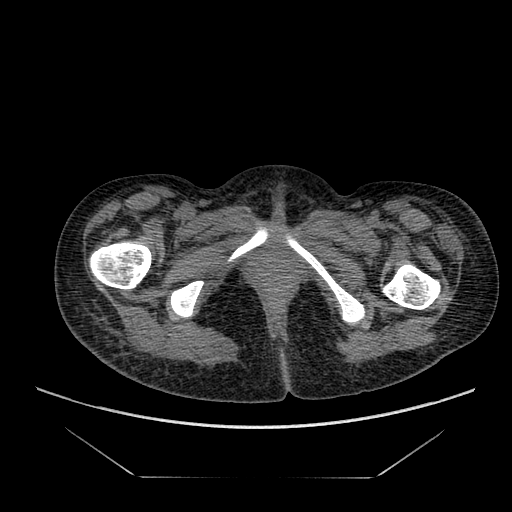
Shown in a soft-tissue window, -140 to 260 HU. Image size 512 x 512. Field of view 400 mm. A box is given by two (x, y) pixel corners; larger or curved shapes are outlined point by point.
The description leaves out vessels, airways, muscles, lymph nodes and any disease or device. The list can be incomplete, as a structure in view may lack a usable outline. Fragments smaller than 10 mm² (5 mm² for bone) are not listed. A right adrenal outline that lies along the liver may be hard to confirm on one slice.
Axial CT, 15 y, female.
Outlined structures:
- Rectum: (258, 271)-(288, 312); area 6.2 cm²
- Upper right femur: (90, 243)-(151, 288); area 13.7 cm²
- Upper left femur: (384, 264)-(440, 309); area 10.5 cm²
- Remaining bones: (170, 281)-(203, 316); outline (259, 230) (263, 230) (266, 233) (264, 241) (244, 253) (232, 258) (231, 256) (233, 253) (239, 247) (250, 240); outline (290, 240) (294, 240) (310, 253) (319, 262) (332, 279) (344, 291) (361, 304) (363, 307) (363, 315) (358, 320) (347, 321) (343, 318) (341, 305) (333, 290) (315, 268) (291, 246) (289, 242)
- Body surface (skin): outline (272, 164) (295, 166) (312, 172) (343, 194) (373, 182) (415, 182) (441, 188) (464, 201) (482, 223) (497, 265) (497, 301) (485, 329) (470, 343) (432, 367) (394, 385) (345, 397) (286, 397) (271, 403) (204, 401) (151, 389) (110, 368) (73, 335) (58, 306) (54, 264) (64, 225) (83, 198) (107, 182) (128, 176) (167, 174) (203, 188) (213, 188) (245, 170)